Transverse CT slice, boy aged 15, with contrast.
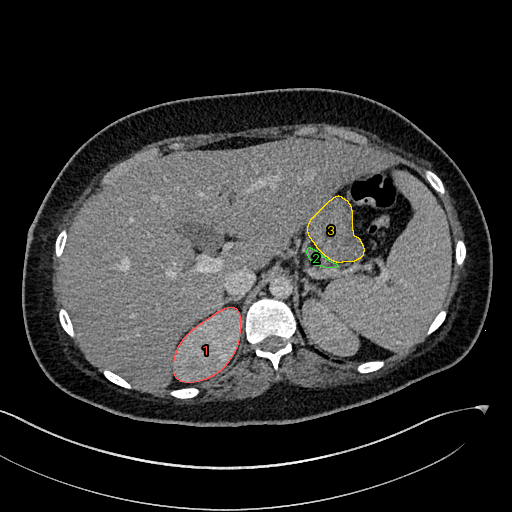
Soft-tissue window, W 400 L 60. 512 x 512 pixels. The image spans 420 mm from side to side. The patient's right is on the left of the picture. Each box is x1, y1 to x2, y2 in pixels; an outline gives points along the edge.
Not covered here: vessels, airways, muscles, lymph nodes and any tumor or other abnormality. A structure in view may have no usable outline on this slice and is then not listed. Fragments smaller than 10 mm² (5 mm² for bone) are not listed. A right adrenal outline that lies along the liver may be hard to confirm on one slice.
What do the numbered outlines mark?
1: right kidney
2: pancreas
3: stomach
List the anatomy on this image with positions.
Vertebral canal: outline [269, 335, 277, 335, 281, 337, 284, 339, 285, 345, 275, 351, 269, 351, 264, 349, 262, 347, 262, 343]
Liver: outline [297, 137, 320, 137, 357, 144, 393, 156, 397, 161, 356, 177, 343, 186, 262, 271, 245, 266, 229, 270, 223, 277, 223, 305, 181, 336, 173, 351, 171, 381, 165, 387, 147, 389, 133, 385, 94, 363, 80, 346, 72, 320, 56, 288, 56, 275, 72, 222, 81, 207, 138, 166, 169, 152, 186, 149, 223, 151] with a hole [190, 221, 208, 223, 223, 234, 224, 243, 217, 253, 209, 256, 192, 246, 175, 227, 178, 222]
Gallbladder: outline [190, 222, 208, 224, 216, 228, 222, 234, 223, 243, 217, 252, 209, 255, 205, 253, 201, 249, 192, 245, 176, 227, 176, 224, 178, 223]
Spleen: outline [394, 169, 409, 173, 434, 195, 445, 214, 451, 242, 451, 275, 445, 299, 424, 334, 401, 352, 374, 343, 321, 300, 325, 286, 332, 280, 358, 274, 372, 277, 386, 269, 388, 254, 413, 211, 412, 204, 392, 178]
Stomach: outline [338, 195, 347, 200, 351, 206, 353, 234, 360, 239, 364, 248, 363, 255, 354, 261, 336, 262, 329, 259, 316, 247, 307, 232, 310, 219, 329, 200]
Pancreas: outline [308, 247, 316, 250, 327, 259, 338, 265, 336, 267, 323, 267, 312, 263, 306, 253]
Large bowel: outline [387, 168, 389, 169, 391, 180, 397, 189, 397, 197, 390, 209, 391, 222, 388, 228, 381, 228, 370, 236, 366, 229, 380, 213, 381, 209, 354, 203, 348, 196, 348, 186, 357, 178]
Left adrenal: outline [305, 279, 321, 289, 322, 291, 319, 296, 315, 292, 310, 290, 302, 295]
Right kidney: outline [227, 307, 236, 308, 240, 315, 239, 340, 233, 355, 220, 371, 206, 379, 193, 382, 180, 381, 173, 373, 173, 360, 178, 345, 197, 325]
Left kidney: outline [310, 299, 316, 299, 321, 302, 357, 335, 359, 346, 354, 354, 342, 356, 330, 353, 319, 347, 311, 339, 302, 318, 302, 306]
Bone: outline [62, 232, 65, 233, 66, 240, 62, 252, 59, 255, 57, 255, 56, 240]; outline [61, 310, 64, 310, 69, 317, 72, 325, 73, 335, 70, 335, 63, 328, 60, 322]; outline [105, 371, 109, 371, 119, 376, 129, 385, 129, 387, 124, 387, 109, 380, 104, 374]; outline [186, 388, 194, 388, 197, 390, 197, 393, 192, 397, 187, 398, 176, 397, 171, 393, 173, 391]; outline [263, 299, 282, 302, 289, 309, 295, 323, 295, 329, 288, 338, 277, 335, 275, 332, 271, 332, 255, 343, 248, 340, 246, 335, 248, 312, 254, 303]; outline [289, 343, 291, 345, 291, 350, 287, 353, 282, 354, 279, 357, 276, 369, 272, 361, 268, 357, 262, 357, 256, 354, 257, 349, 263, 352, 270, 352, 274, 354, 277, 351, 284, 348]; outline [367, 362, 383, 363, 379, 368, 373, 371, 361, 372, 358, 369, 359, 366]; outline [428, 172, 434, 174, 439, 179, 443, 187, 443, 192, 437, 190, 431, 184, 427, 176]; outline [442, 311, 445, 313, 443, 321, 434, 330, 428, 333, 435, 318]; outline [458, 242, 461, 242, 465, 248, 465, 256, 461, 263, 458, 263, 456, 259, 456, 246]
Body surface (skin): outline [281, 88, 326, 88, 379, 102, 417, 126, 461, 171, 485, 219, 493, 259, 487, 312, 469, 351, 452, 366, 380, 399, 321, 417, 278, 425, 199, 427, 140, 421, 105, 411, 60, 389, 40, 367, 26, 334, 22, 312, 22, 274, 30, 226, 62, 168, 97, 132, 139, 110, 185, 98]